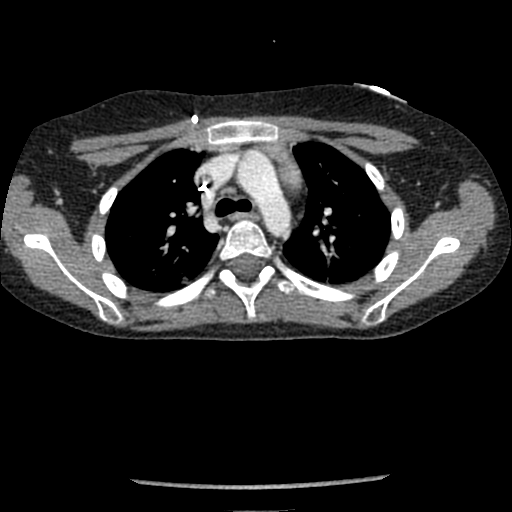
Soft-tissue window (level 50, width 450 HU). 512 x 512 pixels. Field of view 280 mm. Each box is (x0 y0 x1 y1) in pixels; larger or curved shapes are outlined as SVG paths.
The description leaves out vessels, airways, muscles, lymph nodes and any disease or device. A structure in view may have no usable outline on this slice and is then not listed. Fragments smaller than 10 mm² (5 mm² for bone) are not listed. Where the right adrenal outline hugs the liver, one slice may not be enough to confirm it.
CT, axial slice, female aged 9.
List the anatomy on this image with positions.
| Label | Position |
|---|---|
| Right lung | outline M175 150H185L200 157L191 173L199 198L180 205L179 215L199 221L209 234L217 236V242L205 264L194 275L190 277L180 271L174 287L146 289L135 285L119 271L108 250L106 226L118 195L152 163Z with a hole M171 223L178 226L174 235L176 240L161 259L157 248Z |
| Esophagus | (228 213 259 220) |
| Spinal canal | (232 254 258 279) |
| Thymus | (254 144 286 157) |
| Left lung | outline M309 142L328 146L354 164L373 185L389 216V232L379 258L350 279L341 276L339 265L334 268L335 262H342L334 244L338 239L335 233L338 226L329 219L334 213L332 207L320 200L319 219L313 222L310 232L323 256L317 272L303 271L284 253L286 243L298 231L306 215L310 188L294 152L297 146Z with a hole M328 170L340 183L337 188L324 175Z |
| Skeleton | outline M27 234H42L46 236L56 257L66 270L84 287L108 299L115 306L121 315V319H118L117 324H110L100 316V311L95 300L63 272L55 259L49 253L39 248L28 247L24 242V237Z; (91 234 105 261); (100 188 116 213); (102 273 125 297); outline M210 274V277L199 293L189 301L171 306H164L158 303L161 299L166 296L173 294Z; (208 121 277 145); (220 221 270 258); outline M266 266H270L273 268L274 271L256 294L253 300L254 315L250 316L248 314L246 305L242 299L232 288L228 286L220 278V273L226 269L229 270L233 274L235 278L234 280L239 286L251 288L259 282V274Z; outline M281 268L291 270L313 282L339 290L352 296L348 299L340 301L324 300L301 292L295 286L290 292L285 293L280 290L278 284L284 280L289 282L291 280Z; outline M443 237L456 238L459 241L458 247L452 252L441 253L432 258L426 264L422 272L415 279L389 300L385 307L384 317L380 323L373 324L366 321L364 319L366 311L411 277L424 264L438 241Z; (366 164 383 189); (375 252 398 281); (391 208 404 238) |
| Outer skin contour | outline M320 84H366L386 90L452 125L481 152L510 213L511 247L510 257L478 294L414 329L390 337L218 341L123 339L88 333L35 311L1 286V210L22 152L33 132L43 123L136 90L233 94Z |